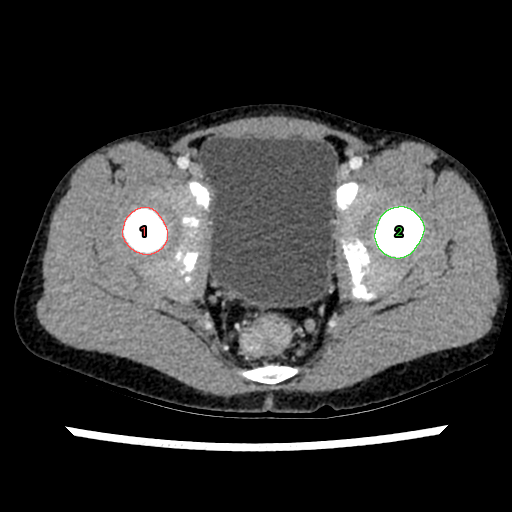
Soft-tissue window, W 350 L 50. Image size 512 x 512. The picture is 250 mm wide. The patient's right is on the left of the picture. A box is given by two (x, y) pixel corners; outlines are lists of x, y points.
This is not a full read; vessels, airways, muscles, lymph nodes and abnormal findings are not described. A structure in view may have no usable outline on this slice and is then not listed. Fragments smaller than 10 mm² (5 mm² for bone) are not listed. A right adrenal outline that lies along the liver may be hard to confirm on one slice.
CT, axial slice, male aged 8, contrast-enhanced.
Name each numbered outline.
1: right femoral head
2: left femoral head
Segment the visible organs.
| Organ or tissue | Where |
|---|---|
| Right femoral head | (122, 207)-(167, 254); 4.1 cm² |
| Urinary bladder | outline (213, 137) (313, 139) (333, 147) (336, 173) (330, 279) (327, 291) (320, 298) (301, 305) (256, 307) (222, 288) (212, 278) (211, 209) (215, 194) (200, 162) (200, 148) (205, 140); 48.1 cm² |
| Rectum | (240, 315)-(293, 359); 4.3 cm² |
| Left femoral head | (374, 206)-(424, 258); 4.8 cm² |
| Other bones | (182, 252)-(197, 273); (183, 217)-(198, 226); (189, 182)-(209, 207); (243, 366)-(297, 384); (336, 182)-(358, 209); outline (357, 241) (359, 241) (363, 245) (369, 258) (368, 263) (361, 267) (361, 271) (364, 273) (359, 282) (365, 287) (366, 291) (369, 294) (370, 293) (373, 295) (367, 299) (356, 297) (353, 294) (353, 288) (355, 287) (355, 285) (352, 281) (352, 274) (344, 253) (344, 244) (347, 245) (351, 243) (354, 245) |
| Skin surface | outline (255, 104) (304, 106) (410, 134) (442, 149) (475, 176) (510, 240) (511, 250) (510, 300) (495, 342) (484, 358) (418, 390) (364, 407) (309, 413) (228, 413) (145, 397) (46, 361) (26, 347) (15, 324) (16, 292) (44, 210) (64, 175) (82, 158) (119, 138) (164, 128) (214, 111) |